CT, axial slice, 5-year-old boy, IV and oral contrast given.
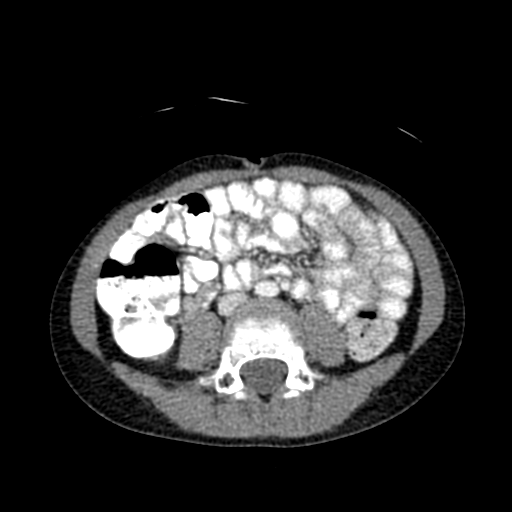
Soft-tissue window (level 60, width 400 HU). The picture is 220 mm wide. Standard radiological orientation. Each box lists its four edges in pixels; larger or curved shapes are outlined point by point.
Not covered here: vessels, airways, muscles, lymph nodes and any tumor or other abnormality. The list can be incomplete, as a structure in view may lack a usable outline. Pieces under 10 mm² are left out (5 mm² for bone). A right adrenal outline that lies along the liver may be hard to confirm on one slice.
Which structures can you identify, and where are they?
The large bowel is at outline (156, 239) (170, 247) (179, 267) (182, 290) (175, 323) (174, 350) (159, 360) (144, 361) (130, 356) (114, 341) (108, 319) (98, 302) (96, 283) (105, 260) (129, 267) (140, 249); outline (362, 308) (373, 310) (394, 321) (397, 324) (397, 334) (394, 340) (380, 353) (366, 361) (358, 362) (351, 357) (347, 349) (347, 328) (355, 312). Small bowel at outline (259, 177) (335, 186) (375, 207) (397, 232) (413, 262) (413, 285) (402, 318) (391, 317) (366, 305) (356, 308) (341, 324) (318, 302) (295, 299) (291, 295) (292, 282) (287, 276) (273, 275) (248, 289) (220, 294) (197, 318) (187, 319) (181, 315) (184, 285) (180, 260) (165, 238) (155, 236) (146, 239) (136, 248) (129, 262) (112, 257) (112, 247) (126, 227) (158, 199). The bone is at outline (248, 319) (259, 323) (274, 320) (287, 327) (291, 339) (303, 351) (307, 368) (314, 374) (311, 378) (313, 386) (310, 389) (299, 390) (297, 395) (285, 397) (284, 394) (290, 390) (286, 385) (288, 365) (276, 357) (256, 357) (240, 366) (238, 374) (243, 385) (240, 390) (243, 397) (237, 398) (233, 393) (219, 392) (216, 389) (212, 376) (220, 367) (224, 349) (231, 345) (235, 328). The body surface (skin) is at outline (286, 152) (320, 156) (375, 178) (410, 202) (434, 229) (453, 263) (464, 302) (463, 334) (447, 372) (422, 399) (399, 416) (356, 435) (298, 447) (226, 447) (189, 443) (139, 433) (98, 414) (64, 378) (50, 338) (52, 297) (76, 247) (117, 202) (182, 162) (214, 154) (260, 157).